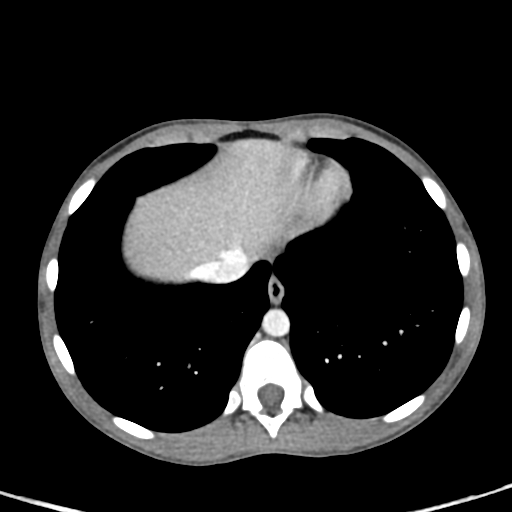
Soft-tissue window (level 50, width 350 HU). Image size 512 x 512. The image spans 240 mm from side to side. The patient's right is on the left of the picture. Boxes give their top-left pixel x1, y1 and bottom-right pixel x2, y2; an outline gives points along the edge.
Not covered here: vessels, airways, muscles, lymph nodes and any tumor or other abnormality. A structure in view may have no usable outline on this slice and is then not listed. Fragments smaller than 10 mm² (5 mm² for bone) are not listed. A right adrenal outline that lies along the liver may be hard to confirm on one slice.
Transverse CT slice, 6 y, girl, contrast given.
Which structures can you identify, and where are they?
Right lung: outline [173, 144, 211, 145, 214, 150, 210, 157, 190, 171, 133, 197, 119, 232, 119, 263, 132, 279, 146, 287, 180, 288, 192, 284, 231, 284, 245, 276, 256, 263, 265, 262, 270, 268, 267, 278, 269, 305, 243, 350, 237, 378, 227, 393, 221, 412, 191, 429, 159, 431, 113, 413, 88, 392, 60, 334, 55, 295, 60, 246, 70, 217, 103, 176, 125, 156, 144, 148]
Liver: outline [241, 139, 263, 139, 293, 146, 281, 163, 284, 194, 292, 214, 309, 228, 252, 261, 240, 277, 230, 281, 191, 280, 160, 284, 133, 274, 126, 264, 123, 240, 135, 203, 142, 196, 203, 168, 229, 145]
Spinal canal: outline [266, 383, 275, 383, 282, 388, 283, 398, 279, 404, 275, 406, 267, 406, 261, 403, 259, 400, 257, 394, 258, 389, 263, 384]
Esophagus: x1=268 y1=273 x2=284 y2=306
Left lung: outline [349, 138, 364, 140, 386, 150, 417, 177, 449, 225, 461, 277, 461, 308, 443, 368, 421, 392, 385, 413, 370, 417, 341, 415, 325, 407, 316, 396, 314, 387, 294, 358, 290, 344, 292, 321, 282, 306, 286, 286, 274, 270, 277, 258, 292, 246, 331, 226, 352, 202, 354, 183, 351, 170, 333, 155, 310, 146, 314, 139]
Heart: outline [295, 149, 308, 150, 331, 158, 346, 172, 349, 179, 349, 198, 317, 226, 308, 225, 302, 221, 288, 200, 284, 163]
Skeleton: x1=46 y1=259 x2=57 y2=289; x1=53 y1=336 x2=73 y2=373; x1=69 y1=180 x2=93 y2=213; x1=114 y1=418 x2=152 y2=438; x1=225 y1=391 x2=240 y2=413; outline [264, 340, 276, 342, 285, 349, 300, 380, 301, 405, 292, 409, 280, 424, 274, 437, 254, 414, 243, 408, 240, 388, 246, 355, 251, 347] with a hole [268, 382, 280, 385, 285, 393, 281, 403, 283, 411, 274, 418, 258, 413, 262, 407, 257, 398, 257, 389]; x1=304 y1=386 x2=321 y2=411; x1=384 y1=396 x2=423 y2=421; x1=424 y1=178 x2=445 y2=207; x1=456 y1=308 x2=469 y2=342; x1=457 y1=244 x2=469 y2=275
Outer skin contour: outline [305, 113, 338, 114, 385, 132, 417, 155, 449, 193, 475, 242, 484, 284, 483, 326, 465, 371, 439, 406, 413, 428, 386, 443, 348, 455, 261, 455, 192, 468, 155, 459, 113, 439, 92, 424, 68, 399, 50, 368, 42, 344, 38, 300, 40, 266, 70, 191, 102, 154, 155, 124, 181, 119, 258, 120]